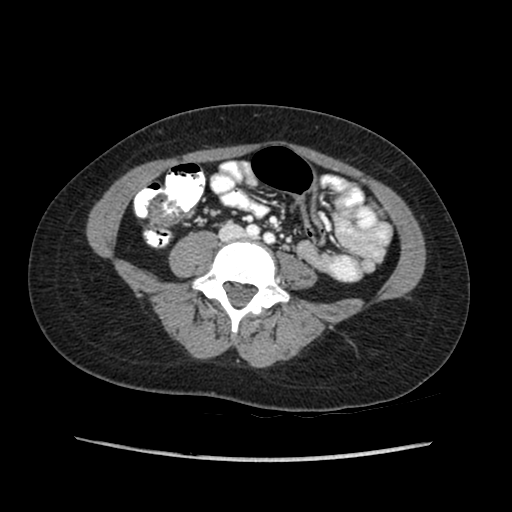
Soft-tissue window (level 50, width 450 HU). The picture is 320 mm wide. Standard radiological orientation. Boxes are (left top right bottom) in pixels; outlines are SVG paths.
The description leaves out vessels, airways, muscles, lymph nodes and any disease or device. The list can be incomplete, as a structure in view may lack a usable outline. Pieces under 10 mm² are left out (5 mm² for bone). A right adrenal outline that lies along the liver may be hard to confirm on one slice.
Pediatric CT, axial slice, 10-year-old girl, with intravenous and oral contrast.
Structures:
Large bowel: outline M190 161L197 163L205 175V184L199 203L194 212L175 227L166 246L152 248L142 239V221L134 213L133 199L149 182L162 183L166 171L172 166Z; outline M274 144L291 148L313 165L317 177L316 214L326 233L325 245H317L307 236L295 199L291 195L261 182L252 172L250 167L252 155L260 148Z
Small bowel: outline M228 161H244L247 163L255 183L247 185L238 182L235 185L241 189L249 199L268 207L269 211L266 214L257 218L248 211L225 206L220 203L211 189L210 178L218 172V166L220 164Z; outline M326 174L351 180L362 188L392 226L391 238L385 247L381 263L354 282L332 277L300 259L296 252L297 244L307 240L318 254L348 253L334 232L332 200L336 194L333 190L322 187L320 179Z
Bone: outline M242 242L254 243L269 254L274 266L273 278L278 280L277 286L287 294L288 298L286 301H277L267 308L262 307L259 313L249 311L239 320L237 330L234 332L231 318L221 303L215 298H209L193 286L198 278L209 272L220 250Z with a hole M227 279L252 283L258 288V292L245 307L235 310L227 301L222 287V283Z
Body surface (skin): outline M223 104L289 106L343 118L393 144L431 183L463 246L469 275V305L465 325L449 357L408 394L376 405L331 413H309L269 411L207 396L139 391L114 385L79 369L58 352L41 330L30 302L28 262L38 224L54 198L87 165L132 133L174 114Z